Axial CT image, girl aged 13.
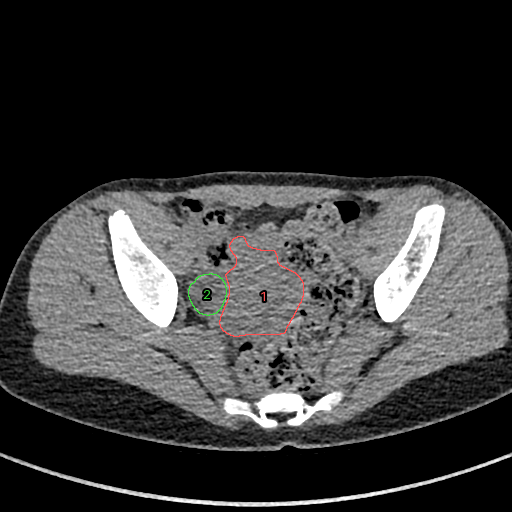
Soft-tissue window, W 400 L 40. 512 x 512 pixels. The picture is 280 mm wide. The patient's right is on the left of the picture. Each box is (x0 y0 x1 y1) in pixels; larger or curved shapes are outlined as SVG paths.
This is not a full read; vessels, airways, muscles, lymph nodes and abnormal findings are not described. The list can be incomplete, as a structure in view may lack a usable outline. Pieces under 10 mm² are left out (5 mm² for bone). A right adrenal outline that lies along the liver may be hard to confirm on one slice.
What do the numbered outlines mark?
1: uterus and cervix
2: gonad (ovary)
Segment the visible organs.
- Large intestine: outline M187 196L211 203L224 202L230 204L237 210L239 216L252 224V230L249 233L234 235L229 239L227 249L234 260L229 268L222 271H210L200 265L198 260L200 231L177 204L178 200Z; outline M344 197L360 200L364 206V217L338 238L331 249L358 276L361 296L339 339L324 361L315 366L298 354L289 337V329L304 303L307 288L303 276L280 259L282 230L288 218H302L311 204Z
- Gonad (ovary): outline M209 273L216 274L222 278L226 287V295L221 308L216 313L206 315L199 313L194 308L188 296V289L190 284L198 276Z
- Uterus and cervix: outline M237 236H243L253 248L274 250L279 264L295 272L303 282L301 302L284 333L233 336L220 327V316L229 294L225 274L236 263L229 244Z
- Rectum: outline M247 337L285 338L304 363L319 371L322 378L321 385L309 392L272 391L256 395L245 393L236 381L234 360L239 342Z
- Small intestine: outline M269 221H273L278 225V238L276 244L272 247H261L251 244L249 242L251 234L260 225Z
- Bones: outline M120 209L128 216L141 241L175 278L176 307L173 317L165 327H160L146 318L130 301L122 287L108 225L110 216Z; outline M334 392H338L340 396L336 402L329 405L330 409L316 410L298 425L288 423L289 420L297 415L295 410L285 411L282 409L267 411L265 417L275 421L276 425L264 427L248 415L242 413L232 414L225 409V402L227 399L244 402L249 406L252 404L255 405L262 398L273 393L297 394L303 400V405L314 406L323 397Z; outline M433 204L444 209L433 261L407 307L393 321H385L376 308L374 283L405 244L416 213L423 207Z
- Skin surface: outline M226 171L309 172L358 177L432 176L453 182L480 199L511 229L510 396L427 427L360 443L317 449L213 451L165 445L103 431L53 415L1 391V288L22 249L46 220L77 197L107 182Z